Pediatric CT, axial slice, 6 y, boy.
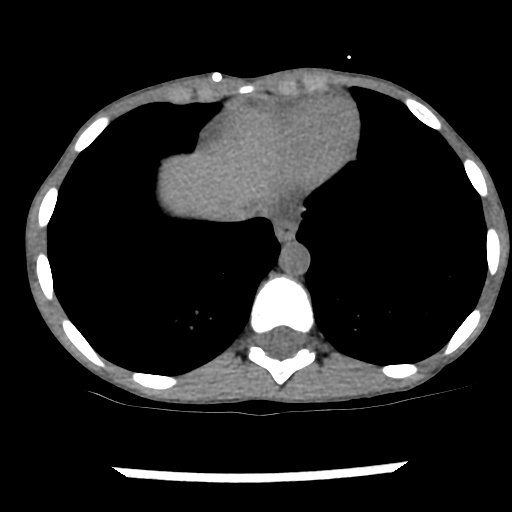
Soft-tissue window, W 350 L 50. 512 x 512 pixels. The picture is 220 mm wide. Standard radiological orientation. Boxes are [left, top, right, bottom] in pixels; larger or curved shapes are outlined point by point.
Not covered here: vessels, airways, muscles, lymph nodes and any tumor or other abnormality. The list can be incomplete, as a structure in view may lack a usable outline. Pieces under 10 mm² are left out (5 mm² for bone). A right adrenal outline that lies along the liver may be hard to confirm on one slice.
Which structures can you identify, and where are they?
The right lung is at outline 155,102 176,106 213,102 220,105 197,132 197,140 190,151 170,153 157,160 152,194 160,214 164,218 185,222 245,222 261,218 270,223 279,243 277,260 257,284 243,328 220,353 176,375 133,371 103,357 72,322 56,296 48,259 48,223 56,207 60,187 78,155 117,118 139,106. Liver at outline 242,105 263,109 276,118 277,138 293,178 290,193 269,212 241,220 208,220 164,213 155,196 162,161 172,155 197,154 209,148 230,112. The vertebral canal is at [264, 326, 299, 359]. Esophagus: [274, 219, 295, 241]. Heart at outline 332,94 348,97 356,107 359,131 355,150 350,159 327,177 312,185 303,185 295,177 284,154 279,136 280,116 288,106. Left lung: outline 354,86 400,102 420,122 437,132 463,165 467,179 481,201 487,270 477,302 444,345 412,363 371,363 339,351 327,339 316,322 306,282 312,256 296,237 310,197 351,162 358,160 362,120 350,90. Bone: [36, 255, 52, 298]; [38, 188, 57, 225]; outline 66,320 72,324 84,338 103,364 102,365 98,365 91,361 72,343 66,335 63,328 63,323; [75, 118, 107, 150]; [133, 374, 175, 389]; [240, 86, 252, 92]; outline 252,347 260,348 266,356 278,361 292,358 302,349 306,349 310,353 313,353 314,358 307,365 295,370 283,382 278,383 266,368 250,359 249,354 251,350 250,349; outline 280,277 287,278 299,285 306,295 312,318 312,322 306,331 281,324 258,332 252,325 252,313 258,294 269,281; [383, 364, 416, 378]; [407, 100, 439, 128]; outline 474,311 477,311 479,313 479,319 474,329 453,351 446,353 446,350 453,335 467,317; [465, 160, 486, 195]; [487, 229, 499, 273]. Body surface (skin): outline 292,68 333,68 412,96 423,103 485,169 503,210 510,218 510,269 499,284 483,326 458,355 419,385 398,393 355,401 309,405 270,402 180,405 146,399 107,381 60,342 34,298 26,261 26,228 38,192 82,129 103,110 121,100 166,82 198,74 252,77.